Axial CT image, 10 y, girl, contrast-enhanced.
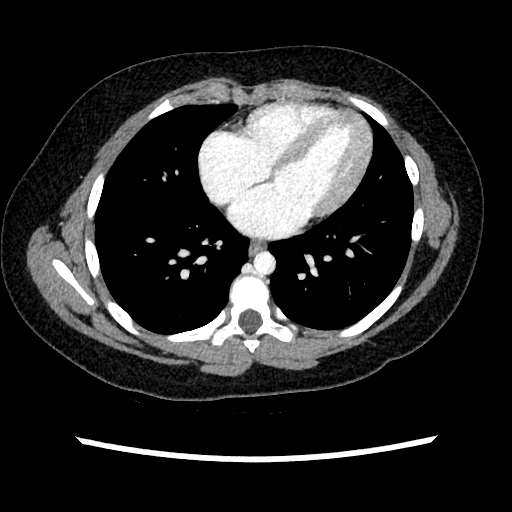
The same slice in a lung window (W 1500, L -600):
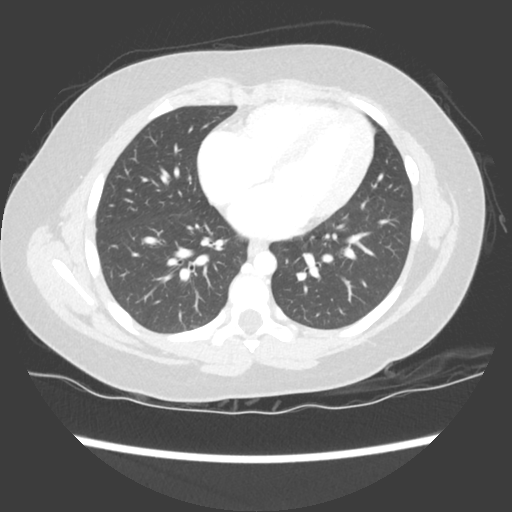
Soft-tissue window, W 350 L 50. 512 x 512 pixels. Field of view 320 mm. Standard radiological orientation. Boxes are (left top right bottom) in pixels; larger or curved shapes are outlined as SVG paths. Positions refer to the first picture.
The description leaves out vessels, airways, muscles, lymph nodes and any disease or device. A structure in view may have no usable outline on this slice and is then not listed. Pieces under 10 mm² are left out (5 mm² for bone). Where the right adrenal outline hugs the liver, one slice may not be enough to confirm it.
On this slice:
| Structure | Location |
|---|---|
| Spinal canal | (238 310 262 331) |
| Right lung | outline M230 104L236 109L203 138L197 150V177L208 202L239 236L247 239V258L229 284L225 304L210 321L175 333L147 329L114 298L100 265L96 247V211L106 177L122 151L155 118L183 106Z with a hole M163 169L168 173L166 184L160 177Z with a hole M148 235L157 241L147 244L143 239Z with a hole M205 237L212 242L216 239L225 241L222 248L216 250L200 243Z with a hole M180 247L190 249L192 255L179 259L176 266H169L167 261Z with a hole M202 253L208 256L206 274H203L202 266H192L194 270L190 277L181 280L179 270Z |
| Left lung | outline M372 122L378 124L393 141L411 185L413 213L407 256L389 292L361 318L336 329L309 327L291 319L274 300L270 280L276 269V258L269 246L272 242L305 234L349 200L372 159Z with a hole M357 233L365 234L358 241L370 254L347 241Z with a hole M348 246L354 251V258L343 254Z with a hole M304 253L314 257L320 275L318 278L308 272Z with a hole M326 253L333 258L330 262L321 259Z with a hole M300 271L306 272L304 280L297 278Z |
| Heart | outline M282 99L338 104L356 110L369 126L372 150L356 188L330 215L297 235L265 240L240 233L206 196L199 176L198 155L210 133L220 129L233 130L256 107Z |
| Esophagus | (249 240 266 256) |
| Bones | outline M55 259L59 260L65 265L71 272L80 287L93 300V303L89 304L78 291L58 273L52 263Z; (85 241 98 276); outline M100 175L103 181L101 193L95 210L92 215L89 216L87 212V206L90 192L94 182Z; outline M109 303L116 304L127 313L131 320V325L137 333L129 331L114 318L108 309Z; (150 100 171 117); outline M222 311L225 314L223 321L214 329L206 339L175 342L168 338L175 334L200 328L214 320Z; outline M250 276L259 279L265 286L267 290L266 303L269 309V317L275 323L287 328L292 334L291 339L289 341H283L267 332L256 333L262 325L263 320L261 314L257 310L248 307L238 315L237 324L242 330V333L229 335L218 345L213 343L214 335L231 321V309L234 305L231 293L234 284L236 281Z; (244 340 259 352); (277 309 284 318); outline M398 287L400 288V290L393 303L368 327L354 335L343 336L341 334L344 330L357 324Z; outline M351 98L361 100L376 108L382 113L386 120V123L382 124L377 121L356 105Z; (405 157 418 183); (412 209 424 240) |
| Skin surface | outline M294 45L346 48L388 64L429 96L469 149L481 181L483 227L471 277L448 319L417 349L357 381L314 391L212 401H169L121 389L88 373L51 347L22 318L1 282V215L14 188L63 116L96 83L140 62L189 52H231Z |